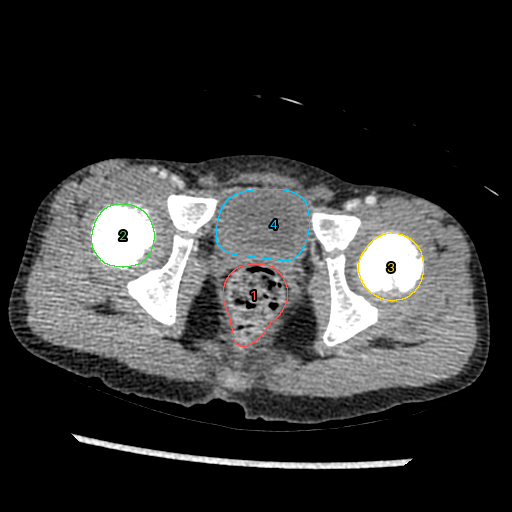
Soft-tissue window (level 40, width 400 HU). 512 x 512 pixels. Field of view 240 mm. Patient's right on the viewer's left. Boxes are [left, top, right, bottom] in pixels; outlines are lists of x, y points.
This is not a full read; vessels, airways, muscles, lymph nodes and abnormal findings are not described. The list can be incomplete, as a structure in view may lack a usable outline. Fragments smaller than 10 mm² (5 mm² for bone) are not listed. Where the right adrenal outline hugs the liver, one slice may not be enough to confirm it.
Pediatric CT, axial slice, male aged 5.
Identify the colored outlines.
1: rectum
2: right femoral head
3: left femoral head
4: urinary bladder
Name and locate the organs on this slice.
- Urinary bladder: outline 252,189 289,190 305,200 309,230 305,245 293,259 236,255 217,244 216,225 223,204 234,194; about 12.6 cm² on this slice
- Rectum: outline 248,264 265,264 275,268 285,281 287,300 280,314 259,338 250,345 240,346 233,339 230,318 223,301 223,286 226,278 235,268; about 8.7 cm² on this slice
- Right femoral head: outline 113,204 134,205 143,210 151,221 154,231 153,245 148,256 141,263 123,267 109,265 100,260 92,248 91,234 94,222 104,208; about 7.2 cm² on this slice
- Left femoral head: outline 389,232 410,238 420,249 423,260 423,274 418,287 409,296 396,300 383,299 371,293 362,283 358,272 358,262 367,245 376,237; about 7.8 cm² on this slice
- Other bones: outline 175,235 193,241 178,285 175,320 171,324 165,324 145,310 129,293 127,285 151,270 161,269 167,263 172,253; [167, 195, 216, 233]; [312, 213, 360, 251]; outline 340,255 343,255 345,259 344,277 348,288 376,308 378,314 374,323 351,337 334,345 327,345 323,336 330,317 331,293 326,259 334,259
- Outer skin contour: outline 246,154 290,158 351,182 409,192 449,213 469,236 485,281 489,345 485,363 477,377 463,389 430,401 352,419 285,424 253,419 227,403 183,406 128,395 52,365 24,347 10,322 10,295 34,216 54,187 81,168 103,160 149,158 191,162